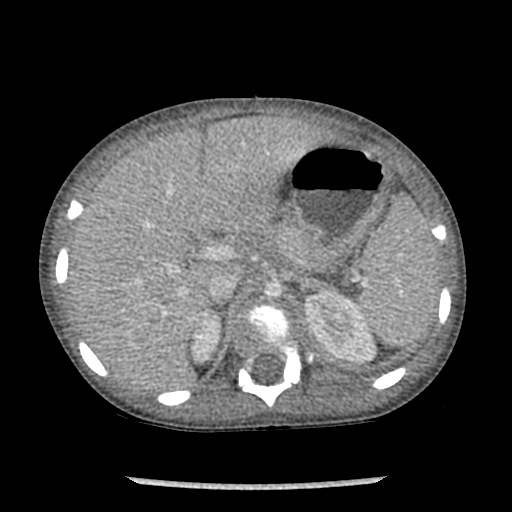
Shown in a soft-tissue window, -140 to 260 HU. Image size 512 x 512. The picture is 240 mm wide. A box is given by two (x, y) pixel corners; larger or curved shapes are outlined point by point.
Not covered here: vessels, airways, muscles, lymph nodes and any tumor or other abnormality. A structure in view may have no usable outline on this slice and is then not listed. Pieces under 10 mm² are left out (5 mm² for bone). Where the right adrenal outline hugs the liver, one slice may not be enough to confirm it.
Pediatric CT, axial slice, 4-year-old boy, with intravenous contrast.
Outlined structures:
- Spinal canal: (252, 354)-(283, 385)
- Liver: outline (243, 117) (314, 122) (331, 127) (340, 135) (337, 139) (303, 148) (281, 170) (273, 185) (273, 231) (267, 240) (215, 231) (200, 235) (189, 243) (187, 250) (204, 268) (206, 275) (205, 300) (193, 316) (184, 342) (185, 362) (193, 372) (195, 384) (154, 389) (125, 383) (106, 367) (91, 346) (72, 302) (70, 266) (82, 212) (100, 178) (126, 153) (176, 130)
- Spleen: outline (396, 191) (405, 192) (415, 204) (431, 239) (435, 258) (432, 315) (418, 335) (406, 343) (391, 342) (378, 334) (366, 318) (362, 299) (364, 249) (388, 212)
- Stomach: outline (338, 143) (359, 144) (377, 152) (387, 162) (392, 181) (383, 207) (359, 245) (349, 256) (333, 261) (323, 257) (315, 240) (294, 221) (279, 213) (277, 206) (280, 186) (296, 158) (311, 148)
- Pancreas: (277, 224)-(312, 266)
- Right kidney: (191, 310)-(221, 366)
- Left kidney: outline (319, 293) (343, 295) (359, 307) (375, 344) (376, 353) (372, 359) (363, 362) (342, 359) (331, 354) (319, 343) (312, 332) (305, 309) (306, 300)
- Skeleton: (55, 249)-(68, 283); (67, 200)-(82, 219); (79, 342)-(106, 375); (158, 390)-(189, 405); outline (283, 346) (294, 348) (296, 351) (300, 363) (299, 379) (296, 383) (292, 383) (289, 387) (279, 393) (270, 406) (259, 396) (254, 393) (246, 392) (242, 389) (239, 384) (239, 372) (241, 369) (245, 370) (252, 382) (256, 385) (273, 386) (280, 384) (284, 381) (283, 373) (287, 358) (287, 355) (282, 347); (250, 306)-(287, 341); (373, 368)-(405, 389); (432, 225)-(445, 240); (439, 289)-(450, 322)
- Outer skin contour: outline (231, 97) (312, 100) (363, 116) (398, 138) (424, 163) (451, 205) (465, 258) (466, 294) (461, 327) (446, 362) (433, 380) (409, 402) (383, 417) (349, 425) (269, 431) (197, 432) (151, 425) (128, 415) (101, 397) (74, 366) (54, 332) (40, 291) (40, 242) (52, 202) (71, 170) (101, 139) (135, 118) (183, 102)